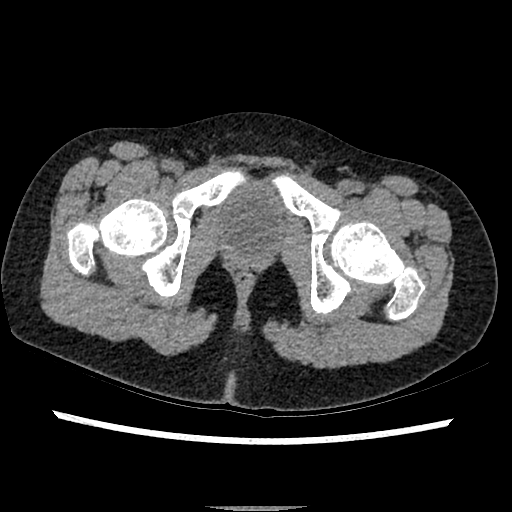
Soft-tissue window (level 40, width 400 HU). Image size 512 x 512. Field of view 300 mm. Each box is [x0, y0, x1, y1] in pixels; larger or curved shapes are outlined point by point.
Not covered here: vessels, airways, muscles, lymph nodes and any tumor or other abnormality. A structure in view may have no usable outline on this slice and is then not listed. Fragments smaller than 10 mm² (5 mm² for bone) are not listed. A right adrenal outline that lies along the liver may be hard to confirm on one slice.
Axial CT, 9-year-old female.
Anatomy:
Urinary bladder: outline 250,182 263,182 271,187 281,207 283,224 279,246 273,255 260,260 242,261 232,259 222,252 218,242 218,226 228,198 237,189
Rectum: outline 240,270 248,270 253,276 251,285 248,291 244,294 240,294 238,292 235,283 235,275
Uterus and cervix: [231, 261, 257, 269]
Right proximal femur: outline 82,223 87,224 95,229 98,234 98,238 92,243 92,255 94,264 93,269 89,273 84,273 80,271 72,263 69,254 68,234 72,229; outline 130,200 142,200 153,204 162,213 166,224 166,235 160,244 142,254 116,252 103,242 100,233 102,220 120,205
Left proximal femur: outline 356,223 374,225 403,266 412,268 424,285 415,308 407,316 391,319 385,312 386,305 396,291 393,279 387,282 359,279 347,274 334,263 331,254 333,237 343,226
Other bones: outline 224,172 238,172 243,179 219,203 201,204 193,210 188,218 190,236 179,289 171,296 161,295 150,285 142,266 147,260 170,246 177,237 173,200 183,191 196,187; outline 279,177 290,178 315,198 339,212 331,230 332,235 322,246 322,256 326,264 349,284 350,290 341,303 328,312 317,312 312,307 310,299 312,226 304,215 298,215 286,206 274,181
Skin surface: outline 235,112 262,112 301,120 357,148 425,166 452,181 477,213 495,260 495,306 479,341 458,359 407,389 356,405 318,411 261,411 171,399 109,379 23,342 12,329 1,297 1,253 22,198 42,166 66,143 92,130 121,126 165,128